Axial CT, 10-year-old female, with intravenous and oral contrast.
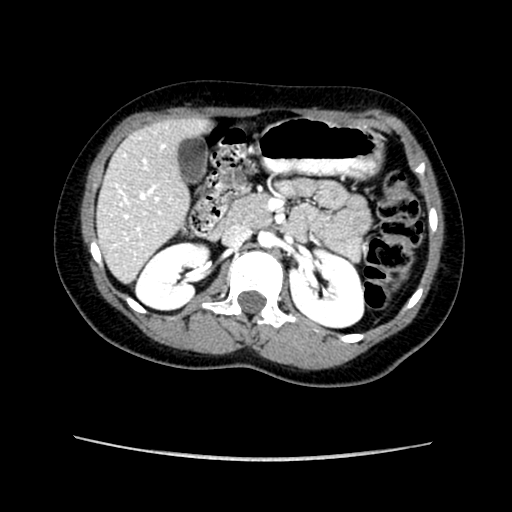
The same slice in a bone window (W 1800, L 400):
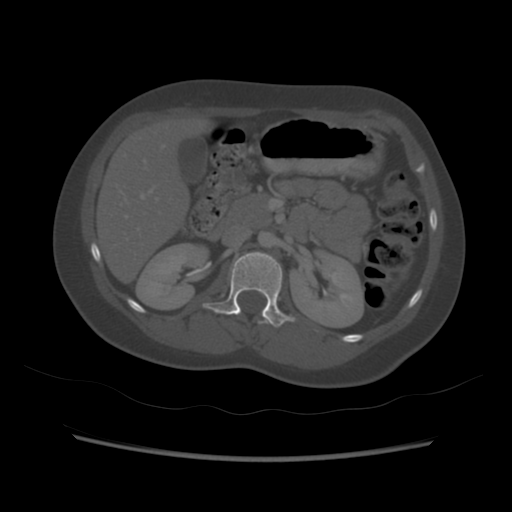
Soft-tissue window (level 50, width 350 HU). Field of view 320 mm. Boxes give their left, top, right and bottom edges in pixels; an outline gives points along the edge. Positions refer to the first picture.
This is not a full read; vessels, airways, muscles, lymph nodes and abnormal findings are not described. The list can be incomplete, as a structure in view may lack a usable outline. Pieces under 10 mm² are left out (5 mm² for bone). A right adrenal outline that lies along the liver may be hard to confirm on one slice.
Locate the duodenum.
Outline (225, 217) (229, 218) (229, 225) (225, 228) (218, 238) (214, 240) (208, 239) (207, 235) (218, 222); left=281, top=220, right=306, bottom=243.
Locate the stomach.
Outline (299, 117) (361, 127) (373, 132) (382, 149) (376, 172) (364, 178) (345, 174) (278, 175) (268, 172) (258, 153) (260, 134) (273, 124).
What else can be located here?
Spinal canal: left=238, top=291, right=265, bottom=312
Liver: outline (194, 117) (206, 118) (210, 126) (204, 131) (181, 137) (174, 148) (175, 168) (188, 193) (185, 216) (134, 277) (128, 282) (121, 281) (106, 263) (96, 223) (100, 189) (110, 160) (132, 133) (156, 122)
Gallbladder: left=176, top=136, right=206, bottom=181
Pancreas: left=229, top=193, right=272, bottom=228
Small intestine: outline (296, 177) (332, 180) (365, 198) (373, 219) (362, 237) (360, 262) (354, 262) (323, 244) (304, 223) (290, 214) (294, 205) (303, 200) (283, 195) (274, 187) (273, 181)
Large intestine: outline (223, 120) (236, 121) (245, 128) (248, 133) (246, 149) (255, 159) (257, 170) (249, 177) (249, 184) (242, 191) (226, 197) (225, 209) (221, 216) (204, 237) (199, 237) (190, 227) (189, 218) (206, 177) (212, 170) (209, 131) (216, 122); outline (392, 170) (401, 170) (408, 186) (416, 194) (424, 231) (419, 245) (412, 250) (410, 270) (396, 272) (391, 277) (388, 305) (383, 310) (376, 310) (365, 304) (363, 256) (367, 240) (379, 234) (375, 209) (384, 197) (383, 183)
Right kidney: outline (181, 243) (201, 244) (208, 250) (207, 260) (201, 266) (186, 267) (181, 276) (183, 281) (193, 287) (193, 295) (184, 304) (174, 309) (156, 309) (147, 305) (138, 298) (135, 292) (135, 286) (142, 270) (157, 253)
Left kidney: outline (316, 248) (347, 260) (357, 272) (363, 295) (363, 313) (350, 325) (338, 328) (322, 325) (307, 317) (292, 298) (289, 284) (289, 272) (292, 268) (300, 270) (309, 282) (316, 284) (322, 278) (318, 269) (318, 259) (313, 253)
Skeleton: left=91, top=242, right=100, bottom=262; left=127, top=298, right=145, bottom=312; outline (255, 251) (269, 254) (280, 265) (282, 281) (276, 304) (282, 313) (294, 317) (294, 321) (285, 321) (277, 327) (270, 323) (258, 323) (259, 320) (264, 319) (261, 311) (267, 300) (263, 294) (254, 289) (244, 290) (238, 294) (237, 303) (241, 311) (237, 315) (217, 313) (202, 305) (207, 302) (224, 302) (228, 298) (230, 268) (236, 254) (239, 257); left=341, top=334, right=362, bottom=342; left=407, top=289, right=422, bottom=307; left=416, top=163, right=424, bottom=172; left=429, top=209, right=437, bottom=230
Outer skin contour: outline (191, 80) (370, 88) (399, 100) (421, 121) (445, 166) (459, 202) (465, 241) (463, 268) (457, 295) (443, 323) (424, 344) (390, 372) (358, 385) (312, 387) (243, 367) (171, 367) (116, 347) (100, 336) (80, 314) (58, 274) (53, 246) (56, 209) (68, 173) (86, 143) (117, 110) (146, 92)